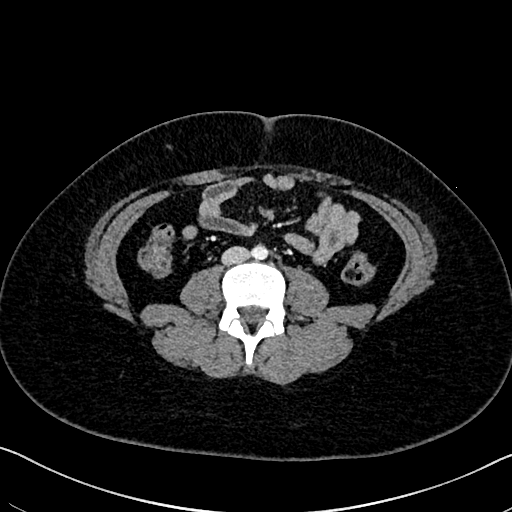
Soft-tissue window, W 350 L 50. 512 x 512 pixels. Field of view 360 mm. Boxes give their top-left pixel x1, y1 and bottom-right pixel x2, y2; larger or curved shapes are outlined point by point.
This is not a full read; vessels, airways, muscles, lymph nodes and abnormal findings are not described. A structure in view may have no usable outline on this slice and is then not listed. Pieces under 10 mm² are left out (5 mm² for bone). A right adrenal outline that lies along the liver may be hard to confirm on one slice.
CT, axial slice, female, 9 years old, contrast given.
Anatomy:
The large intestine is at outline [163, 222, 169, 224, 174, 233, 171, 243, 173, 270, 169, 275, 156, 279, 151, 273, 144, 271, 139, 266, 136, 256, 141, 246, 149, 238, 155, 225]; outline [359, 248, 367, 254, 367, 257, 375, 266, 376, 271, 374, 277, 369, 282, 361, 286, 354, 286, 348, 284, 343, 280, 342, 270, 353, 252]. Small intestine: outline [234, 178, 255, 178, 255, 180, 241, 185, 236, 195, 224, 199, 219, 205, 219, 213, 223, 217, 231, 220, 254, 223, 256, 229, 251, 236, 239, 235, 217, 229, 209, 229, 199, 223, 198, 213, 203, 191, 211, 184]; x1=258 y1=207 x2=274 y2=221; outline [266, 174, 271, 174, 276, 177, 281, 175, 288, 175, 295, 180, 295, 183, 290, 189, 277, 190, 264, 183, 263, 177]; outline [319, 191, 327, 192, 333, 203, 354, 210, 359, 215, 360, 222, 357, 238, 352, 243, 336, 252, 326, 262, 315, 264, 307, 254, 287, 243, 283, 235, 287, 232, 293, 232, 314, 244, 316, 249, 319, 248, 319, 239, 306, 227, 307, 221, 319, 208, 321, 199, 316, 194]. Skeleton: outline [252, 263, 270, 266, 280, 273, 284, 283, 282, 299, 284, 315, 283, 331, 261, 338, 253, 350, 249, 364, 246, 362, 244, 342, 239, 337, 221, 329, 219, 324, 227, 306, 222, 288, 224, 276, 236, 266] with a hole [250, 304, 269, 308, 267, 320, 255, 336, 246, 335, 236, 319, 239, 316, 236, 308]. Outer skin contour: outline [220, 110, 250, 112, 266, 117, 315, 114, 367, 128, 426, 166, 479, 219, 510, 274, 511, 369, 493, 399, 472, 420, 441, 439, 394, 455, 267, 461, 169, 451, 100, 437, 55, 418, 20, 388, 1, 360, 0, 284, 1, 276, 30, 225, 63, 189, 119, 144, 163, 122].